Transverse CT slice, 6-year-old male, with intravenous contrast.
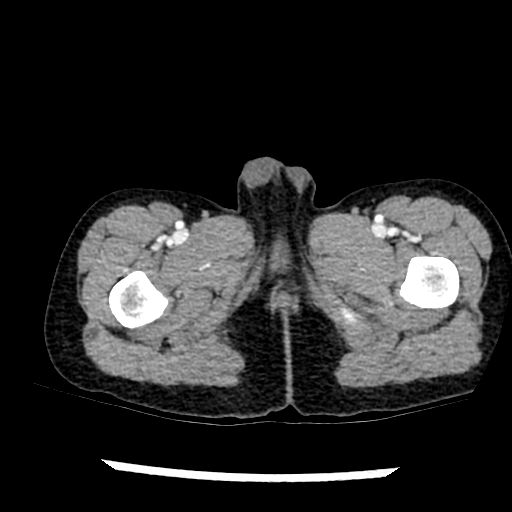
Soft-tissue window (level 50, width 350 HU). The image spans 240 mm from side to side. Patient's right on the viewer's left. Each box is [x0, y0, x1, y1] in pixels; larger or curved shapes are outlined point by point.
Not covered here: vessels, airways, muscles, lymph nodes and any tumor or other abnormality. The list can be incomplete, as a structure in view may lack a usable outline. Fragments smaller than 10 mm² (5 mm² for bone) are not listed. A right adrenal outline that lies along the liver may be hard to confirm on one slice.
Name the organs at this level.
Gonads (testes), right proximal femur and left proximal femur.
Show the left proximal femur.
Outline 418,256 445,257 455,265 459,278 459,288 457,296 452,303 442,307 423,308 410,304 401,296 400,287 406,278 409,261 413,257.
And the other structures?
- Gonads (testes): [241, 157, 276, 188]; [286, 166, 310, 192]
- Right proximal femur: [109, 270, 168, 327]
- Outer skin contour: outline 258,158 272,158 306,167 314,177 312,181 318,195 326,201 337,200 377,184 427,178 462,186 485,204 510,238 510,301 487,362 468,391 412,409 348,417 278,412 246,419 210,419 141,407 80,389 62,377 46,346 46,307 64,246 88,208 108,194 131,188 182,191 216,202 227,202 236,191 244,167